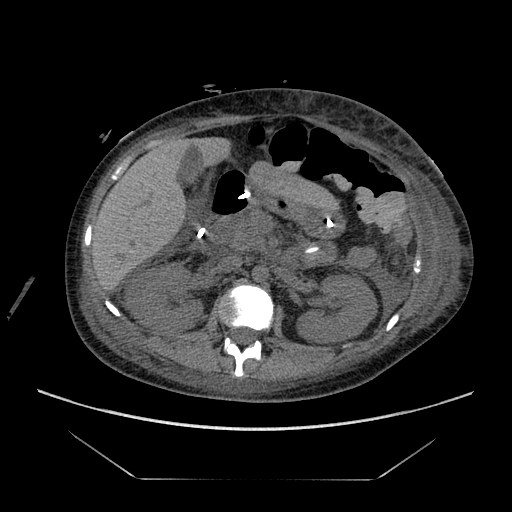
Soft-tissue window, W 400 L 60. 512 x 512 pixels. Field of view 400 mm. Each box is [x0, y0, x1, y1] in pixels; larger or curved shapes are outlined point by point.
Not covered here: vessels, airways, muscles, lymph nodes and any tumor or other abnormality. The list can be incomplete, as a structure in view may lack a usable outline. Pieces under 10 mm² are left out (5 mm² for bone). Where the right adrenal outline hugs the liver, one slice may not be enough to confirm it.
Axial CT, 15 y, female.
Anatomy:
Spinal canal: [231, 326, 256, 344]. Liver: outline 210,137 226,139 230,143 229,153 221,161 203,166 201,148 194,143 186,148 175,174 185,200 183,220 175,235 133,266 112,289 102,288 94,268 92,250 98,215 110,191 138,160 155,148 179,140; outline 258,161 265,161 279,170 304,178 323,187 335,199 337,208 334,210 326,210 309,207 256,187 249,180 248,170 252,164. Gallbladder: [179, 145, 202, 185]. The stomach is at outline 248,182 258,190 299,206 320,211 339,211 345,219 345,228 338,237 333,239 308,235 291,219 254,203 248,195. The pancreas is at [220, 209, 272, 252]. Duodenum: outline 235,167 240,168 245,173 244,188 249,205 216,227 217,234 226,247 225,252 220,255 208,253 196,245 194,232 211,199 218,176 222,172; [262, 240, 337, 267]. The small intestine is at [346, 245, 377, 269]. Large intestine: outline 277,120 322,126 367,151 395,173 407,191 411,241 402,245 391,231 383,232 372,221 363,222 354,210 355,196 350,191 341,191 328,181 320,183 292,169 276,166 263,147 247,143 246,132 252,123. Right kidney: outline 168,262 178,262 189,269 187,288 203,307 201,320 188,330 167,332 146,327 131,316 124,303 124,288 133,275 144,268. Left kidney at outline 334,272 351,274 370,288 377,306 375,315 359,334 347,341 322,344 304,339 296,331 296,319 313,304 320,294 323,280. Bones at [85, 228, 91, 243]; [106, 302, 118, 315]; outline 227,339 234,344 241,352 251,347 256,342 260,344 261,347 259,357 246,358 241,365 241,375 236,375 236,360 226,350 225,343; [231, 286, 272, 329]; [388, 316, 397, 328]. Skin surface at outline 282,87 326,92 364,104 400,126 433,161 461,208 471,238 473,269 462,304 433,336 377,376 352,389 316,399 277,403 222,401 175,393 119,373 86,346 74,326 68,307 66,240 72,214 84,186 110,149 152,118 213,91.